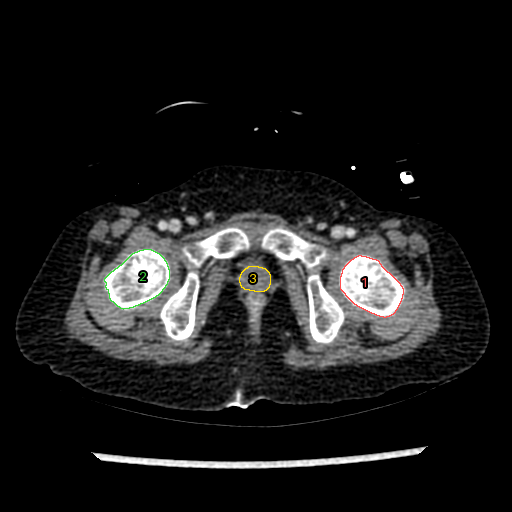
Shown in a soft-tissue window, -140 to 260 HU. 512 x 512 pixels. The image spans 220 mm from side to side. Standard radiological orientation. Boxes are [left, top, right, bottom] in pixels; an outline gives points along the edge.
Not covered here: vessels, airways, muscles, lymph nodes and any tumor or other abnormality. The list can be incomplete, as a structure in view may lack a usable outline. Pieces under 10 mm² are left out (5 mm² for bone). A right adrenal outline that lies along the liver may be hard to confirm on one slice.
CT, axial slice, 2-year-old male, contrast-enhanced.
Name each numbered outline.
1: left proximal femur
2: right proximal femur
3: prostate
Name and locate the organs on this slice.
Urinary bladder: [237, 257, 264, 269]
Rectum: [245, 292, 266, 309]
Prostate: [239, 266, 270, 291]; about 1.3 cm² on this slice
Right proximal femur: outline 143,249 151,249 164,258 169,269 169,279 162,291 155,297 133,307 120,308 110,300 104,278 132,253; about 5.1 cm² on this slice
Left proximal femur: outline 358,255 378,260 402,286 402,298 393,314 383,317 371,313 354,304 340,289 342,269 351,259; about 5.1 cm² on this slice
Other bones: [160, 272, 198, 339]; outline 228,228 236,228 246,236 249,243 248,249 240,250 234,255 223,258 208,255 198,267 190,267 188,265 186,260 187,252 184,247 187,244 196,239 203,241 210,236; outline 276,229 281,229 292,233 311,246 317,247 321,252 325,254 325,256 320,260 318,264 311,267 309,267 299,257 293,259 282,259 274,251 262,244 264,237 271,230; [308, 275, 343, 342]
Outer skin contour: outline 221,165 320,174 343,184 378,207 419,216 445,229 465,254 488,313 488,339 477,362 450,381 404,387 370,399 320,405 265,402 220,411 194,412 164,409 96,393 39,365 22,351 16,336 16,319 21,303 53,243 74,218 101,204 146,198 202,170